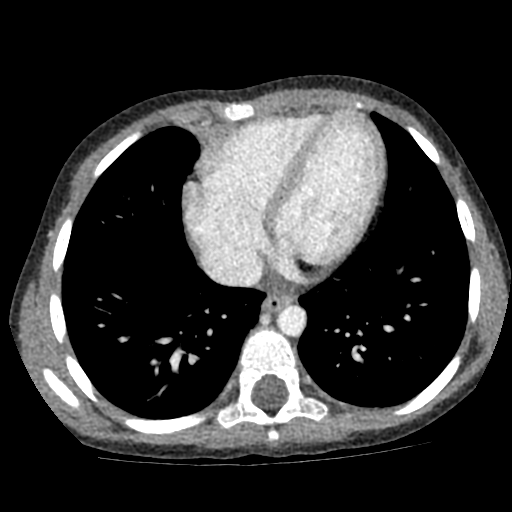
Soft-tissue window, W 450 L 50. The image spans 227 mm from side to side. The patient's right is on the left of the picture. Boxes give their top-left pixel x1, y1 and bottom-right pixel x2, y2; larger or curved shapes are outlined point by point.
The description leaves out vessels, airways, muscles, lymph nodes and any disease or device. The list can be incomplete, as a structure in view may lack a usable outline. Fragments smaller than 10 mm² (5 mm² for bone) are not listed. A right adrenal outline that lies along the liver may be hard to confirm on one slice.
Axial CT image, 5-year-old boy, contrast-enhanced.
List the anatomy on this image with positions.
- Right lung: outline [169, 127, 188, 132, 199, 148, 181, 184, 179, 196, 183, 237, 195, 265, 220, 286, 248, 288, 264, 296, 259, 304, 257, 320, 245, 332, 235, 364, 219, 392, 196, 411, 175, 417, 144, 417, 112, 402, 81, 365, 66, 323, 62, 277, 74, 223, 99, 178, 132, 145, 161, 128] with a hole [162, 335, 172, 335, 176, 339, 165, 346, 148, 345] with a hole [180, 340, 187, 351, 196, 353, 201, 359, 193, 366, 184, 359, 180, 363, 181, 376, 172, 375, 164, 364, 155, 378, 152, 368, 146, 363, 154, 356, 167, 358] with a hole [168, 381, 171, 383, 160, 398, 146, 401]
- Heart: outline [338, 109, 355, 110, 365, 115, 378, 130, 386, 156, 385, 182, 379, 201, 351, 251, 328, 273, 305, 285, 294, 284, 272, 274, 245, 286, 225, 285, 210, 278, 192, 253, 182, 217, 184, 182, 207, 145, 224, 130, 247, 120]
- Spinal canal: x1=250 y1=374 x2=288 y2=408
- Esophagus: x1=261 y1=292 x2=294 y2=313
- Bones: outline [45, 369, 50, 370, 71, 391, 78, 401, 78, 405, 76, 407, 64, 401, 51, 388, 44, 377, 43, 371]; x1=49 y1=294 x2=65 y2=342; outline [68, 219, 70, 220, 71, 227, 67, 247, 61, 263, 55, 270, 53, 267, 53, 250, 59, 231]; outline [68, 356, 76, 361, 89, 380, 92, 393, 96, 400, 93, 400, 88, 397, 70, 375, 66, 363, 66, 358]; outline [136, 133, 138, 134, 136, 139, 128, 145, 98, 175, 95, 175, 95, 169, 101, 160, 118, 144, 129, 136]; x1=126 y1=416 x2=203 y2=433; outline [266, 329, 280, 334, 289, 344, 301, 395, 324, 405, 326, 412, 319, 420, 295, 416, 286, 422, 257, 424, 241, 421, 224, 427, 217, 418, 220, 411, 234, 406, 239, 400, 240, 374, 243, 369, 241, 360, 246, 344, 257, 332] with a hole [265, 373, 274, 373, 283, 379, 289, 392, 288, 400, 274, 418, 269, 418, 250, 400, 254, 383]; x1=225 y1=104 x2=253 y2=120; x1=268 y1=430 x2=278 y2=439; outline [456, 357, 458, 357, 459, 362, 455, 372, 448, 382, 433, 398, 420, 408, 409, 413, 396, 413, 398, 410, 409, 404, 429, 386]; outline [410, 127, 421, 134, 435, 148, 439, 158, 439, 162, 435, 162, 432, 160, 421, 148, 408, 129]; x1=457 y1=200 x2=475 y2=240; x1=469 y1=268 x2=480 y2=321
- Skin surface: outline [318, 74, 370, 80, 417, 103, 447, 135, 485, 199, 510, 251, 507, 299, 510, 304, 477, 381, 459, 402, 417, 431, 394, 441, 358, 449, 287, 457, 160, 459, 111, 453, 85, 443, 59, 418, 38, 389, 22, 358, 11, 324, 12, 300, 20, 273, 52, 188, 67, 159, 94, 129, 144, 100, 181, 90, 234, 89, 281, 78]